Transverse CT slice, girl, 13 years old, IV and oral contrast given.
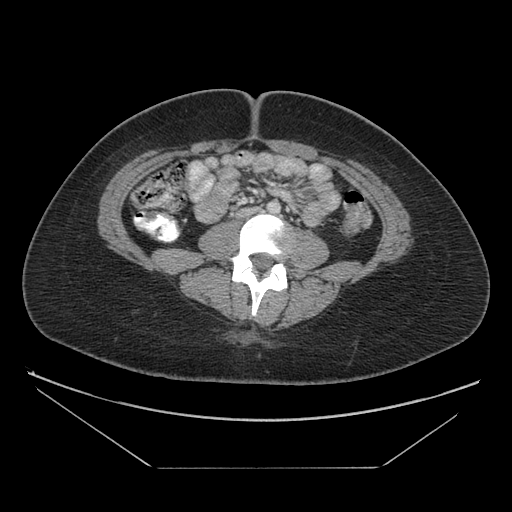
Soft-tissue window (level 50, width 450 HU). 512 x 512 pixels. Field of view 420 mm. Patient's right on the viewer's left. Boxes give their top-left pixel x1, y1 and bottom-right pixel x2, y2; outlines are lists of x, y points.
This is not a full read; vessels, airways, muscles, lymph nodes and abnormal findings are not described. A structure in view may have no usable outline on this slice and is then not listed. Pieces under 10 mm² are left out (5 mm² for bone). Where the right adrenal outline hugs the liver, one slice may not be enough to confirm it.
Outlined structures:
| Structure | Location |
|---|---|
| Large intestine | outline [182, 159, 187, 162, 183, 179, 186, 202, 180, 213, 180, 233, 176, 239, 171, 241, 158, 241, 144, 235, 134, 225, 129, 196, 151, 174]; x1=342 y1=190 x2=373 y2=236 |
| Small intestine | outline [238, 150, 253, 154, 267, 151, 298, 158, 307, 165, 321, 163, 328, 166, 333, 171, 333, 185, 341, 197, 339, 205, 317, 225, 308, 227, 303, 223, 301, 215, 315, 194, 307, 177, 282, 177, 271, 169, 265, 173, 256, 173, 247, 167, 239, 167, 237, 169, 241, 179, 225, 213, 212, 223, 198, 221, 185, 189, 189, 163, 194, 159, 202, 161, 208, 156, 218, 160, 224, 154, 234, 155]; outline [266, 186, 283, 188, 290, 191, 294, 197, 297, 206, 297, 212, 296, 213, 292, 210, 283, 200, 269, 194, 265, 189] |
| Bones | outline [262, 213, 275, 216, 282, 223, 281, 229, 269, 236, 280, 252, 276, 254, 266, 252, 251, 253, 248, 258, 252, 263, 252, 272, 259, 282, 270, 274, 274, 265, 280, 263, 285, 268, 287, 285, 279, 291, 266, 290, 255, 315, 253, 315, 249, 286, 246, 283, 236, 282, 232, 279, 233, 259, 240, 251, 239, 239, 243, 226, 248, 220] |
| Skin surface | outline [214, 88, 231, 88, 250, 94, 274, 90, 310, 94, 358, 113, 397, 139, 448, 191, 479, 243, 489, 274, 489, 299, 477, 328, 455, 347, 400, 371, 364, 381, 318, 387, 189, 383, 148, 377, 82, 355, 43, 335, 26, 310, 22, 271, 38, 223, 64, 180, 83, 156, 124, 120, 165, 100] |